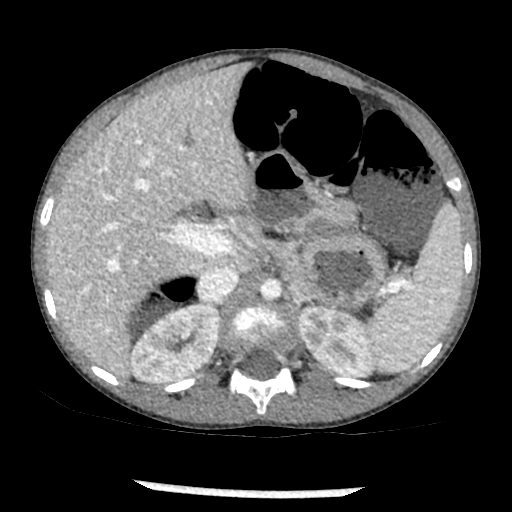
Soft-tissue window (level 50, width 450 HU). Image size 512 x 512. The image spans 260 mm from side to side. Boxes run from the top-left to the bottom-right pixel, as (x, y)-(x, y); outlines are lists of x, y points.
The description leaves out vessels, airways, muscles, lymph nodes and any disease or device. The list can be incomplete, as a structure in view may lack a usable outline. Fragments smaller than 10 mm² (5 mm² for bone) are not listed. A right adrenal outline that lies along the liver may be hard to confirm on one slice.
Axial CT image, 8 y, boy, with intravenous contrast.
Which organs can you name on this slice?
Liver, large bowel, right kidney, gallbladder, vertebral canal, stomach, pancreas, left adrenal, left kidney, small bowel and spleen.
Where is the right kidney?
Outline (198, 304) (213, 307) (219, 317) (217, 341) (206, 361) (188, 375) (171, 381) (147, 382) (136, 378) (130, 370) (130, 359) (138, 340) (168, 314).
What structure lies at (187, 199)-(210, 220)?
Gallbladder.
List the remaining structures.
- Liver: outline (246, 61) (251, 63) (239, 79) (228, 122) (247, 165) (243, 204) (236, 213) (264, 234) (257, 262) (245, 273) (230, 266) (211, 266) (171, 275) (153, 284) (127, 312) (129, 375) (116, 374) (75, 344) (64, 327) (53, 298) (48, 248) (62, 187) (87, 150) (133, 104) (162, 88) with a hole (192, 197) (201, 197) (211, 206) (212, 216) (208, 222) (197, 222) (188, 215) (185, 202)
- Large bowel: outline (185, 275) (195, 277) (196, 288) (192, 298) (156, 319) (132, 344) (130, 342) (128, 328) (128, 314) (131, 309) (147, 292) (160, 282); outline (268, 59) (348, 87) (368, 113) (379, 108) (392, 109) (425, 145) (439, 171) (441, 195) (429, 231) (417, 249) (400, 253) (378, 239) (366, 225) (356, 199) (348, 189) (311, 176) (285, 151) (259, 152) (238, 140) (231, 126) (231, 116) (240, 84) (253, 65)
- Vertebral canal: (243, 351)-(278, 377)
- Stomach: outline (274, 152) (285, 154) (297, 171) (325, 195) (354, 202) (358, 212) (357, 231) (378, 245) (386, 263) (379, 287) (363, 304) (342, 307) (320, 299) (312, 290) (306, 274) (304, 238) (294, 231) (265, 228) (248, 216) (246, 195) (250, 170) (258, 160)
- Pancreas: outline (270, 240) (278, 240) (284, 242) (288, 244) (296, 252) (302, 263) (308, 287) (315, 297) (305, 293) (295, 285) (279, 255) (269, 245) (268, 242)
- Left adrenal: (290, 289)-(313, 305)
- Left kidney: outline (310, 306) (343, 312) (362, 325) (367, 334) (373, 360) (373, 368) (369, 374) (360, 377) (342, 375) (327, 368) (313, 357) (305, 346) (300, 332) (301, 314)
- Small bowel: (326, 185)-(344, 194)
- Spleen: outline (445, 200) (449, 200) (457, 211) (460, 226) (461, 277) (455, 305) (440, 334) (416, 361) (399, 371) (385, 373) (374, 361) (366, 324) (390, 298) (414, 285) (414, 265)
- Bone: (40, 199)-(53, 224); (45, 291)-(55, 315); (93, 367)-(116, 384); (166, 378)-(193, 391); outline (283, 369) (287, 369) (289, 372) (293, 383) (293, 390) (291, 392) (281, 391) (274, 394) (267, 402) (264, 411) (261, 413) (258, 411) (255, 403) (248, 396) (233, 390) (230, 386) (232, 375) (236, 371) (248, 378) (265, 381) (274, 378); (234, 308)-(281, 332); (337, 377)-(367, 387); (422, 345)-(440, 365); (448, 178)-(460, 190); (464, 246)-(471, 270)
- Body surface (skin): outline (229, 49) (308, 52) (335, 60) (387, 84) (415, 103) (435, 123) (459, 158) (471, 186) (479, 223) (480, 263) (477, 291) (467, 323) (447, 358) (421, 386) (389, 407) (354, 423) (326, 429) (193, 429) (156, 421) (115, 402) (85, 380) (60, 351) (40, 310) (31, 268) (32, 220) (48, 169) (65, 140) (93, 109) (130, 84) (180, 60)